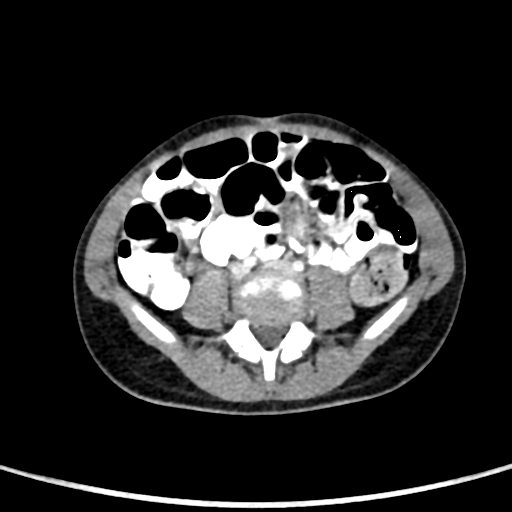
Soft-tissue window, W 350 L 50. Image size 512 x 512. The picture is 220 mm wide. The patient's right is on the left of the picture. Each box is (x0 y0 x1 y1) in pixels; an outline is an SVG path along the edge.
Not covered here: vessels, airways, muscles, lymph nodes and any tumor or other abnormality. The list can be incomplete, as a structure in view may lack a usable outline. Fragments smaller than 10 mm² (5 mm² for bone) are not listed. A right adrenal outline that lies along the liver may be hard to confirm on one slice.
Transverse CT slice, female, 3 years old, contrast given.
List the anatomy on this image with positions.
| Organ or tissue | Where |
|---|---|
| Small bowel | outline M259 130L286 131L353 144L379 161L417 223L419 242L416 250L407 251L387 243L373 245L348 277L327 265L309 263L292 249L261 263L255 255L240 257L224 267L209 268L189 277L184 270L182 243L158 209L148 201L130 202L146 177L171 156Z; area 53.1 cm² |
| Large bowel | outline M141 202L150 204L157 210L181 245L182 269L189 289L183 303L176 309H162L145 294L134 292L118 268L116 247L124 216L129 209Z; outline M381 244L408 252L411 255L410 276L405 287L389 301L369 307H360L352 300L350 295V278L367 251Z; area 15.6 cm² |
| Bone | (134 307 171 341); outline M240 321H244L247 324L257 342L268 351L278 348L295 323L302 324L310 332L311 339L296 358L288 361L278 359L275 363L273 375L268 378L264 373L263 365L259 361H252L242 357L226 340L228 332Z; (244 280 271 294); (278 282 299 298); (367 301 404 337) |
| Body surface (skin) | outline M292 112L328 116L374 140L402 160L433 191L449 213L463 246L465 279L455 318L443 344L435 356L400 387L371 399L315 411L283 415H226L168 407L131 395L109 379L96 364L78 325L72 270L86 223L106 193L137 162L181 130L207 118L226 114L277 116Z |